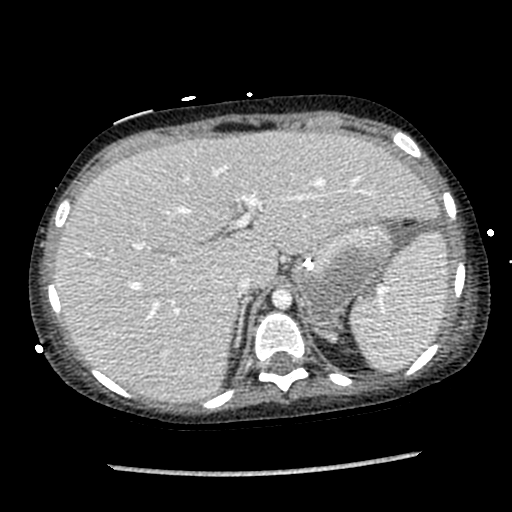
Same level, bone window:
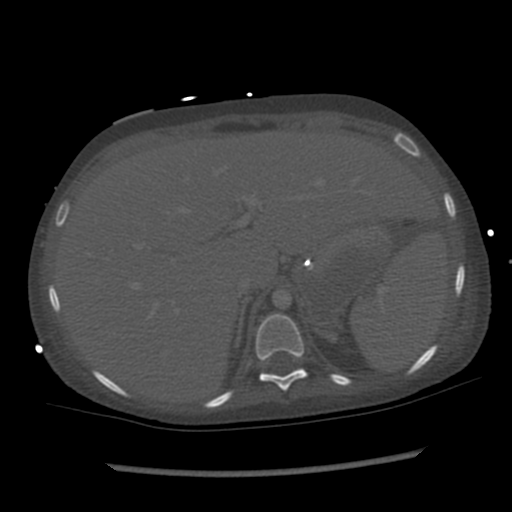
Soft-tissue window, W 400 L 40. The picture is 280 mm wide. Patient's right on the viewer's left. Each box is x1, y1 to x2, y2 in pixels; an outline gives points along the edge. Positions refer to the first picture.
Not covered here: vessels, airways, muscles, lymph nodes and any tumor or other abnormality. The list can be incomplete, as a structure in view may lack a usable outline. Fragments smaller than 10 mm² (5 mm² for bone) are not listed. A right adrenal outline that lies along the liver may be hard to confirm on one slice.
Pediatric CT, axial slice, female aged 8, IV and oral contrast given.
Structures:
The liver is at outline [278, 131, 345, 135, 376, 145, 421, 179, 435, 200, 440, 216, 433, 219, 366, 219, 337, 230, 300, 253, 280, 251, 274, 277, 265, 285, 251, 287, 242, 294, 230, 333, 223, 379, 218, 390, 204, 399, 183, 403, 153, 399, 99, 372, 83, 356, 70, 335, 60, 306, 55, 270, 62, 231, 83, 191, 109, 167, 142, 152, 194, 138, 221, 139]. Right adrenal gland: outline [247, 295, 251, 296, 252, 298, 245, 307, 240, 343, 239, 347, 236, 348, 233, 345, 241, 305, 243, 298]. The spinal canal is at x1=268 y1=351 x2=293 y2=374. The stomach is at outline [371, 224, 382, 225, 387, 230, 389, 256, 331, 324, 327, 327, 317, 325, 292, 277, 292, 264, 325, 241]. Left adrenal gland: x1=310 y1=326 x2=339 y2=343. Spleen at outline [430, 231, 439, 232, 447, 248, 448, 278, 441, 321, 431, 341, 413, 360, 396, 371, 380, 371, 368, 362, 354, 339, 350, 325, 352, 307, 378, 284, 386, 266, 405, 246]. Bones: x1=48 y1=285 x2=60 y2=311; x1=55 y1=201 x2=69 y2=226; outline [95, 370, 118, 385, 125, 391, 127, 395, 124, 396, 105, 386, 93, 374]; x1=205 y1=391 x2=232 y2=408; x1=255 y1=313 x2=304 y2=360; outline [299, 368, 302, 368, 307, 373, 307, 375, 303, 378, 298, 378, 294, 380, 285, 390, 281, 389, 273, 381, 262, 381, 259, 378, 259, 375, 262, 372, 284, 376]; x1=330 y1=373 x2=350 y2=386; outline [399, 132, 407, 136, 415, 144, 419, 151, 418, 156, 414, 156, 408, 153, 395, 143, 394, 136]; outline [433, 345, 437, 346, 434, 354, 421, 367, 409, 374, 407, 372, 414, 362, 423, 352]; x1=443 y1=193 x2=455 y2=217; x1=454 y1=264 x2=464 y2=295. Skin surface: outline [300, 94, 354, 96, 389, 108, 424, 136, 460, 183, 482, 231, 489, 269, 487, 326, 471, 359, 446, 379, 390, 402, 305, 417, 212, 425, 166, 423, 127, 414, 101, 405, 70, 387, 39, 349, 30, 312, 28, 276, 38, 225, 51, 196, 75, 158, 106, 128, 138, 112].